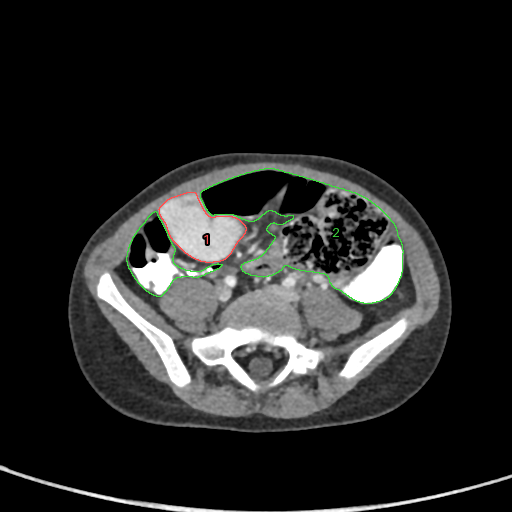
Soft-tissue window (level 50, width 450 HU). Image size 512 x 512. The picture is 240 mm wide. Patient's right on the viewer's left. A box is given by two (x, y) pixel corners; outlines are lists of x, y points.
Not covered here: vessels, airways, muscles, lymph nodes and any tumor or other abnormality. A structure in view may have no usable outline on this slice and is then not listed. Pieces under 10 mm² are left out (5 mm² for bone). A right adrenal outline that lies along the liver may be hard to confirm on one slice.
Pediatric CT, axial slice, 3-year-old girl, contrast given.
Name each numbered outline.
1: small intestine
2: large intestine
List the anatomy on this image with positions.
Large intestine: outline (154, 211) (157, 212) (175, 248) (172, 259) (176, 265) (191, 271) (200, 271) (217, 263) (222, 265) (198, 277) (177, 277) (161, 296) (146, 291) (128, 268) (126, 256) (132, 237); outline (264, 168) (282, 170) (355, 192) (370, 200) (390, 218) (403, 253) (401, 276) (388, 297) (372, 303) (359, 302) (334, 288) (325, 274) (287, 265) (263, 277) (242, 271) (241, 264) (260, 256) (274, 239) (266, 230) (267, 226) (273, 222) (282, 224) (293, 216) (271, 210) (254, 221) (232, 214) (211, 215) (200, 198) (200, 192) (228, 178)
Small intestine: outline (186, 192) (196, 193) (209, 216) (232, 216) (245, 225) (245, 233) (225, 259) (213, 262) (200, 261) (185, 253) (170, 237) (158, 209) (167, 199)
Skeleton: outline (105, 273) (109, 274) (120, 295) (134, 311) (171, 338) (176, 353) (189, 376) (189, 382) (183, 386) (176, 385) (170, 379) (160, 355) (146, 335) (125, 315) (98, 296) (97, 286) (100, 278); outline (228, 327) (236, 330) (256, 328) (274, 337) (291, 336) (297, 343) (307, 349) (319, 352) (321, 356) (313, 368) (307, 368) (304, 373) (296, 373) (292, 370) (281, 381) (272, 385) (289, 360) (289, 352) (286, 348) (263, 338) (238, 345) (230, 352) (230, 355) (257, 386) (255, 389) (251, 389) (234, 377) (223, 364) (208, 365) (192, 349) (192, 342) (196, 338) (211, 336); outline (401, 319) (405, 320) (406, 326) (399, 337) (377, 353) (352, 377) (347, 378) (345, 376) (340, 375) (350, 356) (356, 349) (384, 332)
Outer skin contour: outline (218, 154) (309, 154) (343, 160) (382, 178) (418, 211) (429, 227) (447, 269) (451, 319) (435, 370) (407, 401) (388, 413) (357, 423) (299, 431) (248, 433) (168, 427) (139, 421) (113, 409) (90, 386) (74, 354) (68, 325) (70, 284) (84, 246) (107, 219) (149, 184) (179, 166)